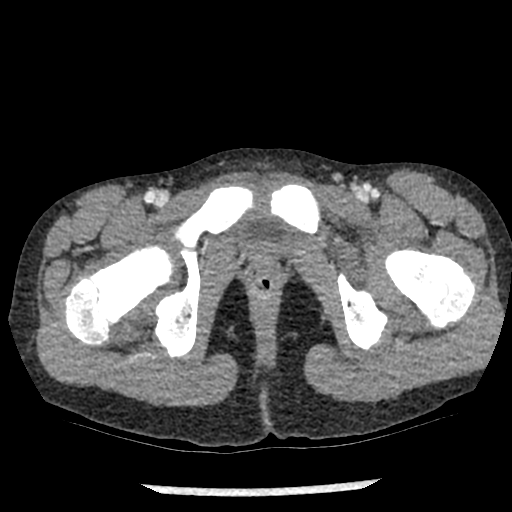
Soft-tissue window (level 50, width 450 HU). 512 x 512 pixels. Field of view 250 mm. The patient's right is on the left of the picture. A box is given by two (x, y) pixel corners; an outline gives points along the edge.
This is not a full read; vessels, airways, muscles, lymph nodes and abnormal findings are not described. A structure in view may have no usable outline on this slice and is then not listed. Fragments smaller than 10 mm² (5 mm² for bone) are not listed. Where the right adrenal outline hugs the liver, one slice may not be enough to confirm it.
Pediatric CT, axial slice, 8-year-old girl, contrast-enhanced.
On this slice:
Urinary bladder: (237, 210)-(288, 256). Rectum: (250, 275)-(276, 306). The right proximal femur is at outline (144, 248) (157, 248) (169, 253) (174, 260) (173, 273) (117, 322) (107, 346) (97, 348) (82, 343) (66, 323) (65, 301) (68, 294) (83, 278). Left proximal femur: outline (404, 249) (449, 258) (469, 276) (474, 286) (474, 294) (467, 312) (455, 324) (445, 328) (434, 326) (422, 310) (393, 283) (384, 261) (392, 252). Other bones: outline (230, 186) (249, 190) (252, 194) (252, 206) (226, 229) (217, 233) (202, 231) (195, 245) (188, 248) (196, 253) (200, 276) (196, 336) (186, 353) (171, 356) (161, 344) (155, 328) (158, 322) (157, 305) (166, 296) (181, 292) (187, 284) (188, 269) (180, 253) (185, 246) (176, 237) (176, 232) (215, 189); (270, 184)-(319, 233); outline (340, 274) (345, 277) (353, 289) (367, 292) (371, 296) (377, 309) (387, 318) (378, 341) (367, 349) (356, 345) (347, 332) (337, 283). Outer skin contour at outline (239, 148) (300, 150) (355, 164) (431, 164) (462, 175) (488, 197) (510, 228) (510, 301) (489, 359) (468, 391) (426, 415) (365, 435) (328, 440) (269, 439) (235, 447) (205, 447) (127, 433) (66, 411) (42, 394) (18, 349) (10, 321) (20, 255) (41, 215) (57, 200) (83, 186) (111, 178) (177, 168).